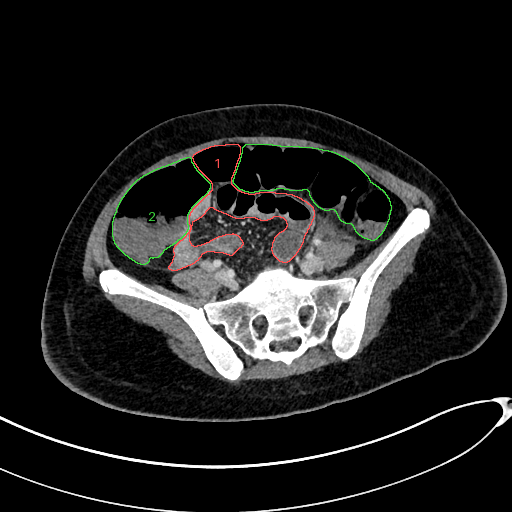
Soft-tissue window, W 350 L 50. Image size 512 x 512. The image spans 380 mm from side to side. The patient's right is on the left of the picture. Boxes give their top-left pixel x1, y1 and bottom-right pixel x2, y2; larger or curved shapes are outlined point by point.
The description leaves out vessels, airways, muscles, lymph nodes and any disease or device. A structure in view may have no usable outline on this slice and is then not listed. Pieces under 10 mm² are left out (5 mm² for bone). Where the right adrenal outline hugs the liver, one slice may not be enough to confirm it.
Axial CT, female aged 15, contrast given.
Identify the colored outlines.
1: small intestine
2: large intestine
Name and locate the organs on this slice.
Large intestine: outline [186, 157, 191, 158, 196, 169, 210, 183, 210, 188, 189, 211, 186, 233, 158, 257, 151, 257, 145, 264, 137, 263, 114, 243, 112, 221, 116, 208, 137, 179]; outline [245, 144, 312, 147, 349, 159, 389, 198, 391, 210, 384, 230, 374, 240, 362, 237, 350, 223, 341, 221, 333, 209, 318, 207, 306, 189, 277, 188, 254, 192, 239, 189, 232, 180]
Small intestine: outline [225, 144, 238, 144, 240, 146, 239, 158, 231, 178, 231, 183, 238, 190, 249, 194, 254, 194, 259, 192, 275, 192, 276, 193, 292, 194, 297, 196, 306, 201, 313, 207, 314, 216, 311, 224, 309, 226, 309, 228, 304, 236, 303, 242, 296, 254, 289, 261, 282, 262, 279, 261, 273, 255, 271, 250, 272, 242, 274, 237, 279, 232, 282, 231, 287, 225, 286, 221, 282, 217, 274, 216, 267, 220, 260, 220, 254, 217, 235, 218, 225, 213, 218, 211, 212, 207, 210, 207, 201, 217, 192, 222, 191, 229, 189, 232, 189, 240, 191, 244, 194, 246, 200, 245, 208, 242, 218, 236, 221, 236, 225, 234, 231, 234, 232, 233, 238, 235, 242, 240, 243, 244, 232, 255, 229, 255, 222, 252, 207, 251, 203, 253, 198, 260, 194, 263, 177, 270, 171, 270, 168, 268, 168, 266, 172, 261, 174, 255, 173, 248, 186, 235, 190, 229, 190, 225, 189, 224, 190, 212, 212, 189, 211, 182, 198, 169, 193, 161, 192, 156, 196, 152, 210, 146, 224, 145]
Bones: outline [417, 208, 427, 212, 429, 225, 408, 240, 378, 274, 371, 289, 357, 350, 347, 358, 336, 354, 332, 341, 340, 317, 350, 304, 348, 301, 338, 307, 325, 338, 309, 346, 288, 364, 247, 353, 227, 335, 223, 323, 210, 321, 204, 309, 206, 321, 241, 362, 239, 375, 230, 379, 215, 368, 197, 336, 179, 314, 146, 299, 111, 294, 103, 289, 99, 280, 103, 271, 114, 269, 159, 294, 196, 309, 229, 300, 261, 273, 276, 269, 299, 279, 331, 281, 353, 278, 357, 285, 362, 274] with a hole [307, 303, 314, 306, 314, 315, 303, 328, 296, 313, 301, 305] with a hole [259, 313, 266, 316, 269, 324, 261, 341, 256, 338, 251, 325, 251, 320] with a hole [295, 335, 302, 339, 302, 343, 294, 352, 275, 353, 269, 350, 272, 339]
Skin surface: outline [246, 104, 302, 106, 346, 120, 408, 154, 444, 184, 496, 254, 507, 283, 507, 303, 501, 318, 475, 350, 355, 399, 306, 413, 253, 421, 177, 421, 126, 413, 80, 395, 52, 372, 44, 358, 41, 340, 46, 286, 60, 241, 89, 189, 125, 147, 158, 124, 186, 114]